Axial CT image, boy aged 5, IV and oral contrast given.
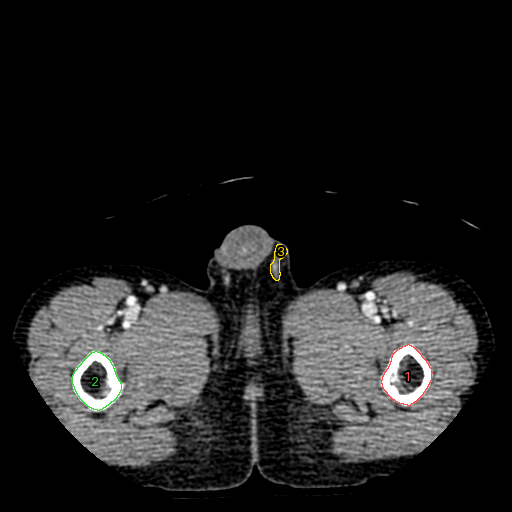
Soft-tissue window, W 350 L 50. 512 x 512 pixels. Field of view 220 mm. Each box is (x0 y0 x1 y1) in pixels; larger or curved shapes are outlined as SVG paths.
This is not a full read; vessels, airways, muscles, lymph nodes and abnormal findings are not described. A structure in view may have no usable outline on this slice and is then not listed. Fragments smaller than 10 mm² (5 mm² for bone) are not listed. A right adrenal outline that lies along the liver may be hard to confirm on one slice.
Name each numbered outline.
1: left proximal femur
2: right proximal femur
3: gonad (testis)
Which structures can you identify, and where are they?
[{"structure": "right proximal femur", "location": ["(72 351 121 410)"], "area": "3.8 cm²"},
{"structure": "gonad (testis)", "location": ["(270 244 287 280)"]},
{"structure": "left proximal femur", "location": ["(381 344 432 405)"], "area": "4.0 cm²"},
{"structure": "skin surface", "location": ["outline M245 226L260 228L279 242H284L289 247L288 256L294 271L305 280H314L361 262L422 261L453 272L481 300L493 338L486 365L452 419L402 465L369 481L331 489H296L260 479L210 492L160 489L132 479L92 452L64 425L40 393L20 354L16 323L25 302L42 283L63 271L96 264L146 266L194 281L204 274L223 239Z"]}]